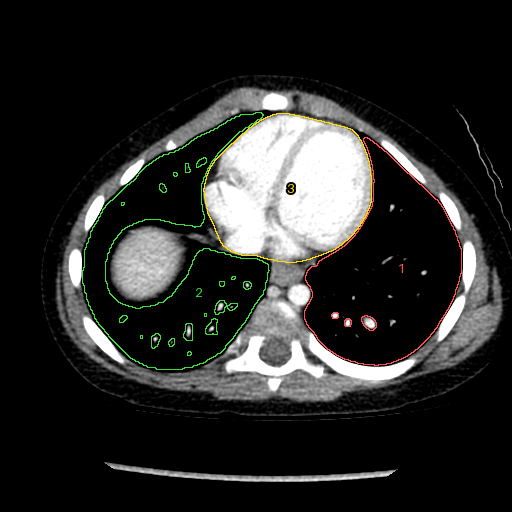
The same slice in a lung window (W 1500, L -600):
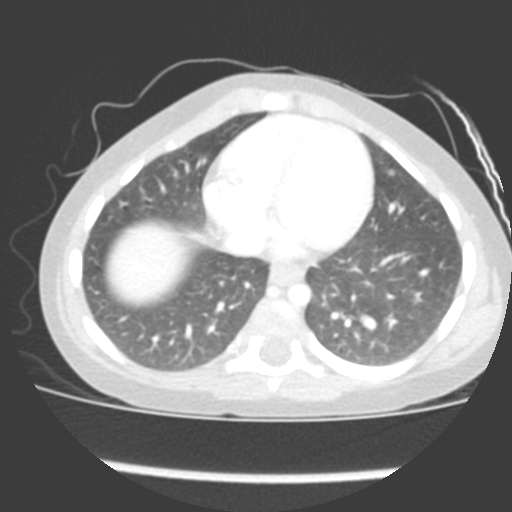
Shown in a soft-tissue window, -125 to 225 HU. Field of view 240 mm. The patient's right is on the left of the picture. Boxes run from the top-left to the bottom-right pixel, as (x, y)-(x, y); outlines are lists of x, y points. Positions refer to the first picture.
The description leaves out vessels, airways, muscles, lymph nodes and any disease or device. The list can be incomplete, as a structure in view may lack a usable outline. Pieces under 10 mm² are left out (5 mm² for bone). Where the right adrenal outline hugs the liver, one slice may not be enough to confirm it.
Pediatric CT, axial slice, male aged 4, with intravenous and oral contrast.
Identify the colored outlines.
1: left lung
2: right lung
3: heart
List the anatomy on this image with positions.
[{"structure": "right lung", "location": ["outline (255, 112) (261, 112) (262, 117) (240, 131) (207, 169) (201, 184) (204, 219) (200, 226) (145, 219) (123, 229) (109, 249) (105, 262) (109, 292) (119, 302) (136, 308) (154, 305) (170, 296) (188, 273) (196, 253) (203, 248) (241, 258) (257, 258) (268, 264) (263, 294) (220, 353) (203, 363) (182, 369) (147, 367) (130, 358) (108, 336) (88, 305) (82, 270) (90, 231) (105, 205) (146, 165) (235, 116) with a hole (214, 318) (217, 320) (217, 333) (207, 334) (205, 329) with a hole (187, 323) (192, 325) (191, 340) (183, 336)"]},
{"structure": "liver", "location": ["outline (144, 219) (168, 220) (182, 227) (193, 241) (194, 257) (185, 278) (167, 298) (152, 305) (127, 307) (115, 301) (108, 291) (107, 260) (118, 235) (131, 223)"]},
{"structure": "heart", "location": ["outline (276, 113) (304, 116) (352, 129) (363, 144) (370, 167) (371, 202) (358, 228) (335, 249) (296, 262) (241, 255) (223, 246) (207, 213) (203, 191) (206, 175) (214, 160) (249, 127)"]},
{"structure": "spinal canal", "location": ["(262, 340)-(290, 365)"]},
{"structure": "esophagus", "location": ["(270, 265)-(300, 286)"]},
{"structure": "left lung", "location": ["outline (364, 137) (386, 151) (438, 200) (461, 248) (459, 281) (437, 327) (407, 356) (378, 365) (357, 363) (336, 355) (317, 339) (304, 319) (304, 310) (312, 296) (305, 280) (307, 270) (343, 246) (358, 230) (372, 205) (373, 171) with a hole (365, 315) (376, 323) (372, 330) (361, 320)"]},
{"structure": "bones", "location": ["(68, 250)-(81, 285)", "outline (86, 317) (90, 319) (107, 338) (122, 359) (122, 361) (114, 359) (92, 339) (84, 325) (84, 318)", "(85, 196)-(103, 229)", "(120, 160)-(143, 183)", "(167, 141)-(175, 149)", "outline (253, 336) (263, 337) (258, 350) (258, 357) (267, 365) (278, 368) (284, 365) (291, 358) (291, 345) (293, 341) (296, 341) (300, 345) (305, 361) (310, 366) (322, 368) (322, 374) (317, 377) (302, 368) (297, 368) (281, 375) (268, 375) (258, 371) (250, 370) (228, 370) (228, 363) (240, 357) (247, 350) (249, 341)", "(263, 93)-(287, 109)", "(268, 378)-(280, 390)", "(278, 303)-(293, 316)", "outline (310, 334) (323, 348) (334, 356) (353, 364) (369, 367) (384, 367) (406, 360) (413, 360) (413, 363) (402, 373) (388, 379) (369, 380) (353, 377) (335, 370) (315, 354) (309, 346)", "outline (383, 141) (389, 143) (400, 152) (421, 174) (424, 181) (419, 180) (408, 171) (382, 144)", "outline (460, 296) (463, 296) (464, 298) (464, 304) (460, 314) (449, 331) (441, 339) (438, 339) (439, 330) (443, 319) (455, 300)", "(440, 194)-(460, 228)", "(463, 242)-(475, 290)"]},
{"structure": "skin surface", "location": ["outline (248, 74) (311, 77) (358, 94) (427, 136) (477, 186) (510, 239) (510, 301) (487, 361) (469, 380) (437, 397) (386, 413) (272, 421) (237, 415) (188, 415) (135, 405) (90, 384) (66, 359) (46, 320) (40, 275) (46, 239) (68, 195) (93, 163) (136, 128) (202, 88)"]}]